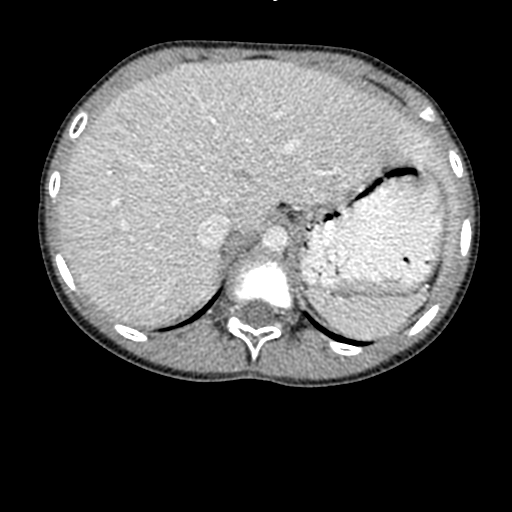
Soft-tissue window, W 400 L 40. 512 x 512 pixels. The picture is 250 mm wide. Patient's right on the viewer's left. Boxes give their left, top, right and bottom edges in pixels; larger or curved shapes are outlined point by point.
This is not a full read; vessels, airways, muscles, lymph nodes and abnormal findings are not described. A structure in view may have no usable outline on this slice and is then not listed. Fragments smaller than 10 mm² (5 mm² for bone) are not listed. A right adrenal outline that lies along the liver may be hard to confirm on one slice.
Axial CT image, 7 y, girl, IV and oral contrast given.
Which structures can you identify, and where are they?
Liver at outline (262, 59) (282, 60) (319, 70) (362, 88) (400, 110) (429, 137) (443, 158) (455, 192) (453, 205) (448, 206) (444, 188) (428, 164) (418, 159) (393, 157) (382, 161) (329, 199) (301, 208) (278, 201) (240, 243) (213, 292) (189, 315) (154, 328) (130, 325) (106, 315) (76, 282) (61, 242) (61, 192) (78, 142) (114, 99) (160, 73) (187, 64). Vertebral canal at outline (255, 299) (260, 299) (267, 302) (273, 310) (273, 317) (271, 321) (266, 325) (253, 325) (249, 323) (244, 317) (243, 313) (246, 305) (250, 301). Stomach at outline (397, 161) (414, 162) (427, 169) (444, 195) (443, 240) (430, 276) (422, 283) (402, 289) (375, 291) (347, 291) (306, 282) (300, 269) (299, 212) (334, 205) (367, 176). Spleen at outline (422, 286) (426, 286) (429, 291) (427, 298) (402, 325) (383, 337) (366, 341) (355, 339) (334, 329) (303, 294) (305, 290) (310, 289) (340, 297) (404, 296). Bone: left=49, top=172, right=59, bottom=196; left=56, top=255, right=74, bottom=288; left=70, top=113, right=86, bottom=137; left=115, top=324, right=145, bottom=341; outline (232, 318) (236, 318) (243, 324) (248, 325) (254, 329) (262, 328) (265, 326) (273, 326) (279, 330) (279, 335) (277, 337) (267, 339) (260, 346) (256, 356) (253, 357) (248, 351) (248, 345) (246, 342) (230, 331) (228, 323); outline (269, 262) (274, 262) (276, 267) (285, 276) (287, 291) (290, 299) (289, 305) (286, 307) (274, 305) (261, 297) (241, 297) (237, 293) (244, 287) (243, 283) (245, 274) (250, 270); left=331, top=342, right=359, bottom=355; left=410, top=306, right=437, bottom=334; left=420, top=108, right=432, bottom=119; left=449, top=151, right=462, bottom=176; left=460, top=220, right=471, bottom=255. The body surface (skin) is at outline (174, 40) (230, 40) (350, 48) (398, 70) (434, 99) (457, 134) (473, 171) (479, 199) (479, 244) (465, 294) (450, 321) (430, 344) (383, 373) (340, 385) (297, 387) (255, 379) (189, 381) (149, 371) (118, 357) (89, 337) (71, 319) (50, 283) (38, 237) (40, 180) (48, 150) (67, 113) (107, 71) (142, 48).